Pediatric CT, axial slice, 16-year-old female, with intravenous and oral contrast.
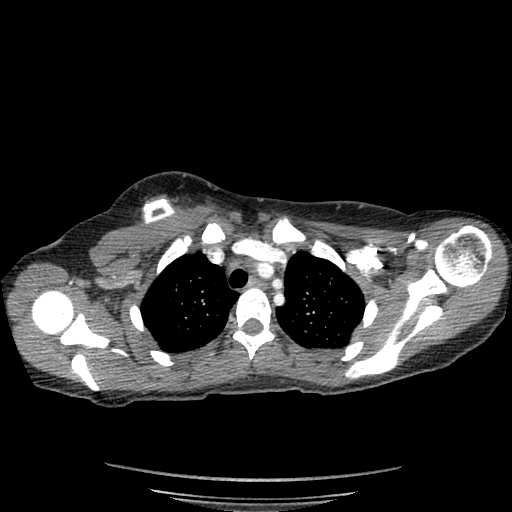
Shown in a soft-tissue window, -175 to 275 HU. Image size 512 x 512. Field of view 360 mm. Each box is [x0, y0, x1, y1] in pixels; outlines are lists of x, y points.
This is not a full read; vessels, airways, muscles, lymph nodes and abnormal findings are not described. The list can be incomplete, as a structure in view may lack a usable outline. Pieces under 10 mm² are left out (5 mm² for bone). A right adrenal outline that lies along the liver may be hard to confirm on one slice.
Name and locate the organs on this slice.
| Structure | Location |
|---|---|
| Spinal canal | [243, 319, 261, 334] |
| Right lung | outline 197,253 222,269 227,285 237,293 237,298 227,311 227,319 217,334 201,345 169,351 162,348 144,322 142,303 171,263 182,256 190,258 |
| Left lung | outline 299,250 333,263 357,284 363,294 363,315 343,347 303,347 285,334 277,322 276,308 285,299 283,277 286,265 |
| Esophagus | [250, 279, 268, 288] |
| Right breast | outline 167,171 181,171 193,174 209,182 213,188 210,192 203,195 161,203 135,214 117,214 112,210 115,201 129,187 144,178 |
| Skeleton | outline 47,291 58,291 64,294 73,306 71,321 73,322 78,314 82,313 88,327 95,334 106,338 108,340 107,345 103,348 87,347 83,344 64,345 60,341 60,337 65,331 64,329 57,333 45,333 40,329 32,318 32,306; outline 78,353 85,358 88,371 98,386 97,390 94,390 89,387 71,367 71,361 73,357; [112, 348, 126, 355]; [129, 305, 143, 331]; [151, 350, 172, 366]; outline 187,235 191,239 190,244 187,247 187,250 169,262 158,272 157,265 162,256 176,240 182,240; [202, 223, 225, 243]; outline 253,287 261,290 267,298 271,310 268,329 274,335 274,338 269,342 263,343 254,352 253,357 250,359 245,346 235,340 232,336 238,330 241,330 247,335 255,335 264,328 261,322 254,317 246,320 239,327 237,324 236,307 238,301 245,291; [272, 218, 304, 243]; outline 317,240 329,246 339,256 345,264 344,269 342,269 329,259 317,256 312,252 312,247; outline 357,341 360,341 362,343 362,348 359,353 350,360 343,360 342,358 346,354 346,348; outline 429,269 433,270 443,282 446,290 437,294 429,293 417,302 415,309 399,327 394,343 399,343 413,331 419,317 427,306 436,305 440,307 442,309 441,315 404,343 397,355 396,364 390,369 380,373 367,373 357,377 347,376 346,372 356,362 372,357 383,347 388,335 395,327 394,325 403,315 409,299 409,284 421,279; [363, 300, 378, 327]; [416, 240, 427, 249]; outline 468,225 481,230 486,235 491,244 491,257 486,263 485,271 480,278 471,285 461,287 451,284 440,275 436,268 434,256 436,248 446,238 |
| Outer skin contour | outline 168,171 194,174 226,190 247,196 299,202 349,200 403,212 458,210 482,216 511,240 510,295 503,316 482,343 442,368 346,393 270,391 215,394 195,400 138,401 108,407 39,386 30,375 14,339 1,295 1,280 23,256 102,212 137,181 |